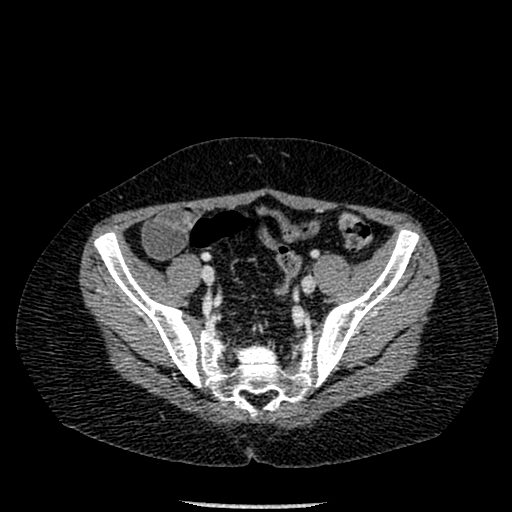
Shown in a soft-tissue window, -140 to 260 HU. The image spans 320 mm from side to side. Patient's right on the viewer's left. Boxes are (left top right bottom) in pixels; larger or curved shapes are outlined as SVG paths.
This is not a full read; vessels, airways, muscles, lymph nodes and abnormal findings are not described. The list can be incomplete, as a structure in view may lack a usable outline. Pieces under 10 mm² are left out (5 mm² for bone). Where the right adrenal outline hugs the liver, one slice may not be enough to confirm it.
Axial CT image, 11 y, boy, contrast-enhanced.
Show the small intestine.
Outline M176 208H203L205 210L187 226L184 233L186 246L182 252L170 259H155L146 252L142 245V229L148 220L160 212Z.
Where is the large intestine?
Outline M230 208L241 210L252 219L245 230L234 237L211 247L194 249L189 245L188 234L192 225L197 220L213 212Z; outline M256 208H273L279 211L288 221L293 223L318 221L319 230L317 234L313 237L292 243L288 242L283 237L278 223L266 215L259 217L255 211Z; outline M261 225H266L269 228L275 240L287 244L304 258L298 274L291 282L288 291L283 294L277 293L275 290L276 286L282 279V274L273 256L258 236L257 229Z; outline M344 213H350L359 216L372 227L373 236L365 247L359 250H350L345 245L337 226L338 218L340 215Z.
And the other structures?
Bones: outline M110 232L115 235L124 263L142 291L150 299L181 312V319L198 353L203 331L217 337L221 349L215 360V371L224 375L233 373L242 364L238 354L250 348H264L272 353L279 368L297 370L304 356L302 343L310 336L311 366L307 373L311 389L296 401L283 399L274 409L266 407L279 395L276 389L260 393L241 389L238 394L255 411L252 415L233 400L221 401L216 397L206 383L209 376L198 357L195 367L200 385L190 381L172 359L150 317L131 300L109 272L94 243Z; outline M403 230L415 233L417 241L401 277L386 295L364 314L336 364L322 382L316 385L318 344L328 315L339 305L362 296L374 284L385 269Z
Skin surface: outline M241 136L303 138L352 152L429 201L451 221L467 243L491 294L497 335L472 391L451 420L432 438L380 455L321 467L285 469L260 463L237 467L188 465L146 457L92 439L65 424L39 391L18 349L16 315L28 276L52 238L86 203L162 158L199 142Z